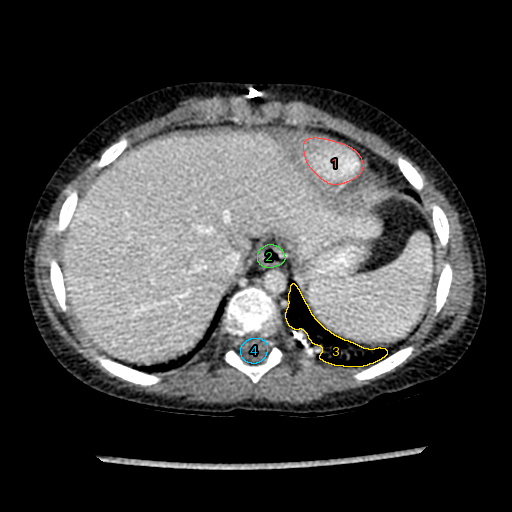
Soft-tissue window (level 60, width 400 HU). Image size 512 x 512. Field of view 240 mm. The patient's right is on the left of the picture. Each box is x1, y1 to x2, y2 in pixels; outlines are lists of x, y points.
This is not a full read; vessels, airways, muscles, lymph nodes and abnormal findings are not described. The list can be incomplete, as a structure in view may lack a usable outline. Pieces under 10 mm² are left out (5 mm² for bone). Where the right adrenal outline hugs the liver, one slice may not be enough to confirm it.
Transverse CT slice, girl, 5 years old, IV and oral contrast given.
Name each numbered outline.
1: heart
2: esophagus
3: left lung
4: spinal canal
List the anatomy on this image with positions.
Liver: outline [212, 128, 272, 134, 320, 193, 350, 212, 382, 219, 386, 229, 316, 252, 306, 250, 279, 233, 256, 234, 241, 265, 220, 291, 203, 334, 190, 350, 159, 361, 126, 358, 96, 339, 74, 313, 66, 283, 66, 235, 80, 202, 121, 151, 161, 134]. Spinal canal: x1=240 y1=338 x2=267 y2=363. The esophagus is at x1=257 y1=244 x2=285 y2=267. The left lung is at outline [292, 283, 299, 289, 311, 313, 326, 329, 364, 348, 385, 348, 387, 354, 381, 359, 363, 366, 334, 365, 320, 359, 319, 355, 322, 348, 312, 343, 302, 329, 294, 329, 286, 321, 285, 312, 289, 302, 288, 293]. The stomach is at x1=301 y1=244 x2=369 y2=277. Heart: x1=303 y1=137 x2=363 y2=184. Spleen at outline [417, 230, 428, 233, 431, 238, 432, 274, 424, 306, 405, 332, 383, 343, 361, 342, 336, 333, 319, 318, 307, 296, 308, 284, 313, 279, 354, 276, 383, 266, 398, 255]. Bones: outline [53, 261, 60, 269, 64, 280, 64, 304, 66, 306, 65, 309, 63, 309, 59, 304, 51, 284, 50, 273, 51, 263]; x1=56 y1=192 x2=77 y2=229; x1=98 y1=140 x2=126 y2=166; outline [102, 360, 108, 360, 149, 376, 153, 376, 157, 379, 157, 381, 149, 385, 134, 383, 110, 372, 102, 364]; x1=226 y1=288 x2=273 y2=335; outline [274, 348, 280, 351, 280, 360, 266, 371, 256, 382, 254, 382, 247, 374, 233, 366, 226, 360, 226, 354, 229, 351, 232, 351, 244, 365, 250, 367, 257, 367, 263, 365, 267, 361, 270, 353]; outline [407, 348, 411, 351, 410, 353, 401, 363, 390, 370, 368, 379, 360, 380, 356, 377, 359, 373, 378, 364, 396, 352]; x1=399 y1=159 x2=422 y2=188; x1=433 y1=206 x2=449 y2=244; outline [446, 265, 452, 272, 452, 280, 450, 282, 446, 300, 437, 311, 437, 286, 440, 275]. The skin surface is at outline [202, 81, 297, 83, 344, 92, 386, 113, 431, 152, 469, 208, 479, 234, 486, 271, 485, 301, 479, 325, 467, 349, 450, 369, 430, 381, 380, 397, 346, 413, 292, 416, 236, 411, 190, 415, 148, 409, 102, 393, 77, 379, 56, 359, 35, 323, 24, 279, 26, 235, 44, 188, 69, 152, 113, 112, 155, 90].